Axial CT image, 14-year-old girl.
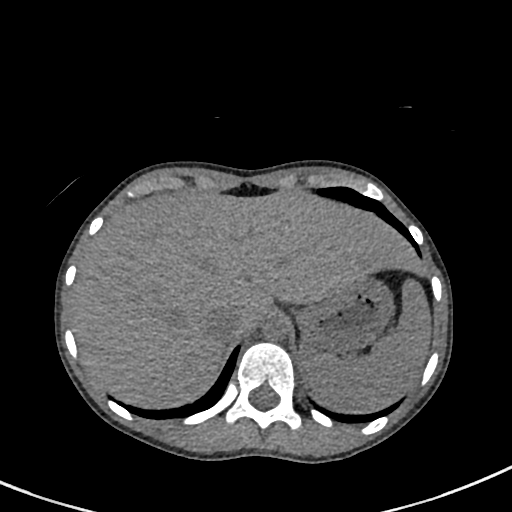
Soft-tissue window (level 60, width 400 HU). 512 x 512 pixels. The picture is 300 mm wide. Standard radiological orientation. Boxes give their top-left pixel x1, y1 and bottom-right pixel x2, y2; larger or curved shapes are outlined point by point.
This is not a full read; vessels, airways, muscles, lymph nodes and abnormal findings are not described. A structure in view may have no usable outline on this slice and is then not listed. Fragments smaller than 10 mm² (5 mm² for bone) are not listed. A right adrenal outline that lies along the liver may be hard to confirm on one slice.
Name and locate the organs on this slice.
| Label | Position |
|---|---|
| Liver | outline [178, 190, 206, 190, 236, 197, 303, 190, 364, 210, 386, 222, 411, 245, 425, 275, 422, 277, 400, 268, 386, 269, 359, 277, 312, 303, 278, 300, 229, 343, 211, 382, 194, 400, 163, 409, 130, 405, 107, 393, 84, 367, 70, 319, 72, 287, 88, 245, 117, 210, 145, 196] |
| Right lung | outline [234, 352, 236, 355, 233, 370, 223, 388, 223, 392, 210, 407, 202, 409, 200, 411, 194, 411, 188, 415, 182, 415, 180, 417, 177, 415, 172, 415, 170, 417, 147, 417, 138, 414, 134, 411, 135, 409, 151, 411, 156, 410, 158, 412, 161, 410, 176, 410, 183, 406, 189, 406, 193, 404, 203, 396, 205, 396, 218, 381, 228, 359] |
| Spinal canal | x1=249 y1=386 x2=279 y2=410 |
| Stomach | outline [365, 277, 373, 277, 382, 282, 393, 299, 391, 315, 379, 335, 368, 345, 343, 353, 322, 353, 305, 348, 294, 313, 334, 296] |
| Spleen | outline [409, 277, 423, 289, 431, 317, 429, 349, 415, 383, 393, 403, 368, 413, 343, 413, 319, 403, 304, 380, 298, 349, 330, 356, 368, 352, 399, 320, 402, 284] |
| Left lung | outline [325, 188, 349, 188, 351, 190, 354, 190, 358, 194, 370, 198, 372, 200, 376, 200, 398, 222, 402, 224, 408, 232, 410, 236, 409, 238, 403, 233, 401, 233, 391, 223, 382, 218, 375, 211, 365, 209, 363, 207, 357, 207, 347, 201, 343, 201, 336, 197, 331, 197, 329, 195, 322, 194, 321, 191]; x1=335 y1=415 x2=376 y2=421 |
| Skeleton | x1=65 y1=331 x2=76 y2=356; x1=66 y1=266 x2=75 y2=284; x1=89 y1=218 x2=102 y2=234; x1=108 y1=401 x2=131 y2=419; outline [230, 384, 234, 385, 237, 393, 228, 405, 211, 417, 199, 423, 185, 423, 185, 420, 190, 416, 203, 412, 214, 406, 225, 395]; outline [262, 343, 279, 347, 287, 354, 291, 362, 293, 377, 291, 407, 300, 419, 300, 424, 296, 428, 292, 428, 282, 420, 275, 420, 262, 427, 253, 418, 247, 416, 238, 417, 231, 422, 226, 419, 228, 411, 235, 404, 241, 391, 238, 370, 242, 358, 252, 346] with a hole [263, 380, 268, 381, 281, 398, 276, 407, 266, 412, 258, 411, 247, 400, 248, 392]; x1=312 y1=410 x2=331 y2=426; x1=362 y1=417 x2=387 y2=434; x1=363 y1=184 x2=382 y2=199; x1=409 y1=226 x2=422 y2=243; x1=422 y1=354 x2=437 y2=384; x1=432 y1=277 x2=441 y2=299 |
| Outer skin contour | outline [300, 160, 341, 162, 371, 174, 411, 213, 435, 246, 451, 287, 453, 336, 447, 368, 432, 396, 405, 424, 381, 442, 349, 457, 322, 463, 260, 456, 213, 461, 191, 459, 142, 442, 106, 422, 89, 406, 68, 375, 58, 351, 54, 329, 58, 272, 82, 223, 123, 180, 154, 164, 195, 161, 255, 169] |